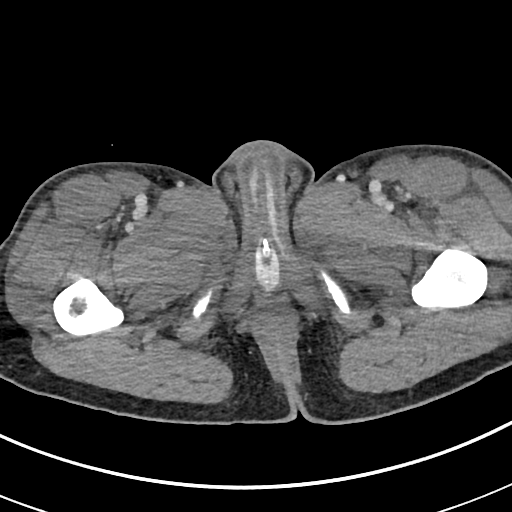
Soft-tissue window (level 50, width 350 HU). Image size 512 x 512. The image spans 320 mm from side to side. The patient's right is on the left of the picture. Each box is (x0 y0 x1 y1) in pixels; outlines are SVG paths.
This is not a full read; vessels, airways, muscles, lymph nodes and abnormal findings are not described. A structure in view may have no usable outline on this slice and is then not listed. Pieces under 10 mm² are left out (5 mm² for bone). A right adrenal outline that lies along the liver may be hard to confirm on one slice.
Transverse CT slice, 16 y, boy, contrast given.
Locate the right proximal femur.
Outline M82 279L90 281L114 307L122 312L123 319L118 324L93 332L79 334L67 331L60 324L55 314L54 302L62 292Z.
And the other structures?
- Left proximal femur: outline M447 250L464 253L480 261L487 272L485 287L480 296L470 303L421 305L414 299L412 289L428 272L437 257Z
- Other bones: (194 295 209 316); outline M323 274L333 282L340 290L347 304V313L342 311L335 302L332 294L328 289V285Z
- Skin surface: outline M259 140L288 148L319 171L379 148L441 144L479 154L509 173L510 369L428 405L350 425H323L306 419L226 425L147 421L36 395L1 381L0 243L29 197L42 183L62 170L93 162L159 164L204 179L237 148Z